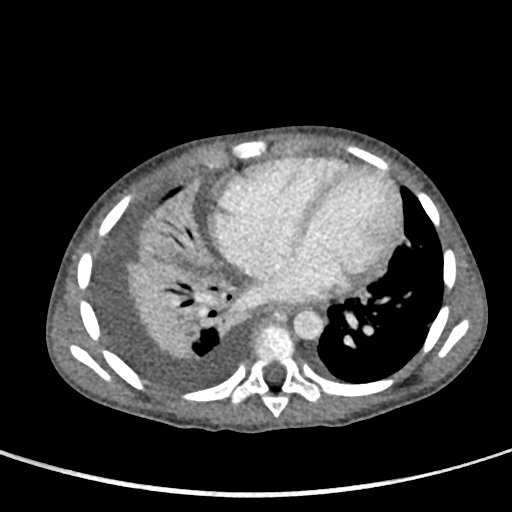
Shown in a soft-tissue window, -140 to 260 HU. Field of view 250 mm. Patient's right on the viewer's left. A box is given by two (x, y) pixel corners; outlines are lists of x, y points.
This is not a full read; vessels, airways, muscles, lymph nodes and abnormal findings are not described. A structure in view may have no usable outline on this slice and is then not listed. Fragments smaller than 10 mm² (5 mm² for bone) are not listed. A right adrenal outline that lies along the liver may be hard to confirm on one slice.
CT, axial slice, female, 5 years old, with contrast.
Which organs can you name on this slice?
Right lung, heart, esophagus, spinal canal and left lung.
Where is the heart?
Outline (312, 155) (357, 162) (389, 175) (399, 196) (401, 234) (384, 270) (360, 289) (308, 303) (262, 297) (255, 291) (254, 281) (231, 265) (214, 246) (206, 221) (208, 199) (218, 179) (234, 168) (265, 160).
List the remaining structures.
- Right lung: (201, 332)-(215, 351)
- Esophagus: (264, 301)-(289, 313)
- Spinal canal: (265, 365)-(284, 382)
- Left lung: outline (404, 188) (417, 199) (439, 242) (443, 262) (441, 302) (435, 316) (425, 324) (427, 332) (419, 348) (398, 369) (372, 381) (348, 381) (335, 375) (318, 351) (322, 335) (334, 320) (329, 310) (335, 307) (343, 317) (344, 324) (339, 326) (343, 331) (342, 344) (358, 351) (354, 340) (356, 334) (370, 338) (383, 327) (371, 321) (369, 317) (377, 316) (379, 312) (369, 306) (375, 308) (390, 304) (400, 310) (404, 301) (414, 293) (409, 289) (395, 299) (388, 293) (377, 297) (371, 290) (389, 271) (398, 249) (405, 247) (415, 252) (424, 246) (419, 243) (415, 247) (404, 229); (347, 302)-(367, 319)
- Skeleton: outline (73, 346) (76, 346) (85, 351) (107, 374) (107, 378) (104, 378) (94, 369) (79, 360) (72, 353) (71, 348); (78, 254)-(91, 287); outline (82, 303) (86, 303) (90, 306) (97, 321) (99, 333) (95, 338) (90, 335) (82, 320) (80, 312) (80, 306); (100, 198)-(128, 233); outline (105, 352) (109, 352) (119, 358) (136, 375) (140, 382) (140, 387) (135, 387) (119, 375) (106, 360) (104, 356); outline (270, 327) (279, 328) (287, 334) (291, 343) (290, 357) (300, 375) (309, 383) (315, 382) (305, 374) (305, 367) (325, 380) (340, 384) (367, 384) (384, 380) (389, 381) (389, 384) (380, 391) (365, 395) (333, 394) (319, 385) (318, 397) (310, 400) (298, 392) (283, 389) (287, 368) (279, 359) (272, 357) (261, 369) (267, 387) (263, 394) (253, 392) (236, 402) (230, 395) (206, 401) (187, 397) (193, 392) (221, 384) (240, 367) (245, 371) (239, 382) (243, 384) (248, 379) (253, 366) (261, 359) (260, 350) (264, 346) (264, 333); (236, 142)-(263, 157); (264, 396)-(286, 415); (351, 148)-(386, 168); (419, 194)-(439, 223); outline (444, 308) (447, 310) (447, 319) (443, 329) (433, 346) (427, 350) (425, 349) (425, 343) (430, 328) (440, 311); (440, 322)-(467, 355); (444, 251)-(455, 285)
- Outer skin contour: outline (291, 125) (339, 127) (376, 138) (410, 159) (438, 189) (473, 254) (487, 302) (484, 337) (465, 368) (431, 395) (365, 421) (339, 427) (267, 433) (174, 427) (107, 407) (70, 386) (50, 358) (46, 318) (66, 248) (93, 203) (128, 171) (173, 146) (209, 136)